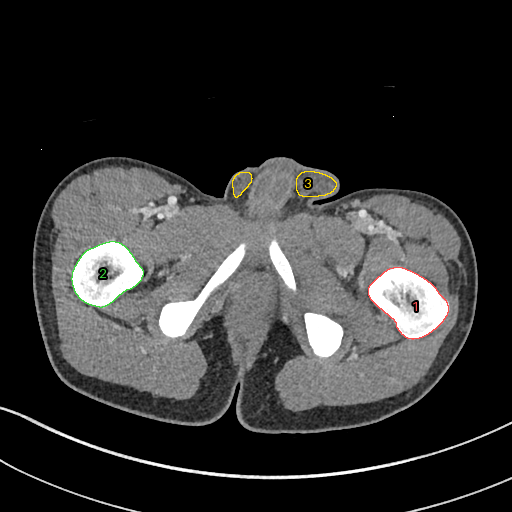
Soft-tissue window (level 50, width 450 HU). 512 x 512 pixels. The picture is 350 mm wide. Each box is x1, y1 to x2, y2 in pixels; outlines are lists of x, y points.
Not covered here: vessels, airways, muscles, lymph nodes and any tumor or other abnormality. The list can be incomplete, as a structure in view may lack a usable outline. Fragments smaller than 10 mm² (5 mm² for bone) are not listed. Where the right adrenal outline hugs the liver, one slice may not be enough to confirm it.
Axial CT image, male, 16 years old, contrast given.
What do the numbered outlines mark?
1: left proximal femur
2: right proximal femur
3: gonads (testes)
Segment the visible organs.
Right proximal femur: outline [109, 241, 124, 245, 142, 268, 143, 275, 135, 286, 124, 291, 109, 304, 99, 307, 88, 304, 78, 297, 74, 291, 71, 277, 74, 266, 86, 250]
Gonads (testes): outline [239, 172, 249, 172, 252, 178, 251, 182, 241, 194, 235, 197, 233, 194, 232, 180, 234, 176]; outline [304, 171, 319, 172, 331, 177, 336, 182, 335, 188, 333, 191, 325, 195, 299, 195, 296, 190, 296, 178, 301, 172]
Left proximal femur: outline [393, 267, 405, 268, 423, 277, 447, 302, 448, 312, 443, 321, 422, 337, 412, 339, 401, 334, 394, 320, 368, 295, 369, 285, 384, 271]
Other bones: outline [240, 245, 243, 245, 244, 252, 239, 264, 209, 293, 185, 332, 176, 337, 166, 335, 159, 324, 160, 314, 163, 307, 171, 302, 194, 300, 201, 293, 224, 260]; outline [273, 241, 277, 243, 289, 263, 295, 283, 294, 288, 291, 288, 286, 284, 272, 262, 270, 256, 270, 245]; outline [307, 313, 320, 314, 325, 316, 341, 327, 341, 341, 338, 348, 332, 354, 326, 357, 321, 357, 314, 352, 308, 340, 308, 335, 306, 331, 304, 316]
Skin surface: outline [107, 157, 125, 157, 153, 164, 212, 195, 222, 192, 240, 171, 282, 157, 328, 172, 343, 192, 391, 188, 421, 192, 436, 198, 459, 218, 475, 255, 475, 311, 461, 349, 440, 379, 405, 409, 369, 425, 321, 433, 261, 433, 245, 427, 232, 412, 202, 425, 176, 425, 135, 415, 79, 393, 58, 376, 46, 352, 32, 287, 34, 239, 44, 206, 59, 183, 76, 168]